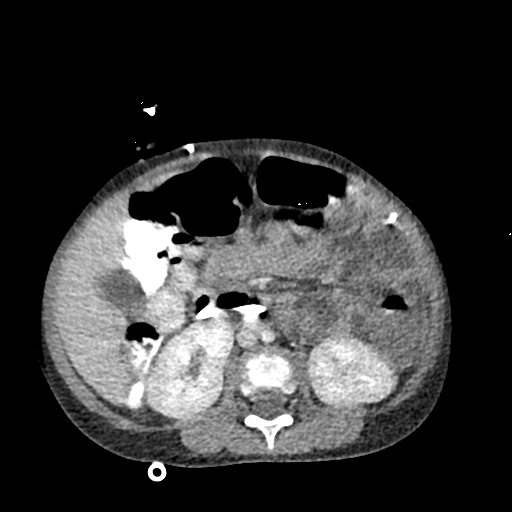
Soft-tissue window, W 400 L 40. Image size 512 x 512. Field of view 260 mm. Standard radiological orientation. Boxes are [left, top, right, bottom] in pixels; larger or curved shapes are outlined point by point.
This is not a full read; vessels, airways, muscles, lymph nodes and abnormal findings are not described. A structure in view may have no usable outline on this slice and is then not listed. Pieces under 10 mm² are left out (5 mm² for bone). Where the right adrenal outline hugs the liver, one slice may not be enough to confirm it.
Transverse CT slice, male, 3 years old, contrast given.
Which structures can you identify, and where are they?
| Organ or tissue | Where |
|---|---|
| Vertebral canal | [248, 388, 289, 419] |
| Liver | outline 127,190 119,263 96,275 89,285 94,297 123,316 119,360 125,397 122,401 112,402 93,389 71,363 58,331 55,294 64,263 77,239 108,203; outline 180,167 183,168 166,177 152,187 137,187 144,181 154,176; area 24.4 cm² |
| Gallbladder | [90, 267, 145, 316]; area 4.7 cm² |
| Duodenum | outline 201,285 236,286 264,294 271,303 273,323 260,329 235,329 227,319 220,316 207,317 190,323 187,316 188,305 193,294; area 7.7 cm² |
| Small bowel | outline 135,190 150,190 155,206 177,222 175,231 169,236 169,267 166,276 160,288 152,293 147,293 135,275 121,263 125,231 124,213 128,195; outline 243,165 253,171 252,191 259,205 265,209 324,209 334,198 346,193 351,179 399,219 421,267 425,291 387,289 365,322 362,340 348,333 333,332 318,338 310,346 298,345 280,334 274,326 270,298 275,293 311,295 312,291 302,283 278,276 252,275 232,284 201,284 198,269 208,250 234,238 243,224 244,208 238,199 245,180; area 63.8 cm² |
| Large bowel | outline 210,155 229,158 243,170 243,183 235,198 242,207 241,223 234,235 206,250 197,267 198,285 187,303 187,324 157,352 144,385 144,405 130,408 125,404 127,390 121,361 122,328 127,318 143,310 146,298 162,287 171,264 170,238 179,225 173,216 158,207 153,189 193,162; outline 265,154 294,156 332,166 346,176 347,187 341,195 332,197 324,207 315,209 267,207 260,202 254,189 259,160; outline 389,290 421,293 426,296 425,346 418,361 412,367 399,372 386,357 365,341 365,330 370,316; area 51.4 cm² |
| Right kidney | outline 214,317 226,320 234,334 223,365 223,382 218,398 201,413 187,418 169,417 154,410 146,401 145,389 158,353 186,327; area 16.4 cm² |
| Left kidney | outline 334,334 357,338 392,366 397,382 388,396 362,405 333,406 315,394 309,380 310,354 321,339; area 12.9 cm² |
| Bone | [241, 355, 292, 395]; outline 284,414 290,416 291,422 287,425 282,426 275,433 273,437 273,444 271,447 268,445 268,441 265,434 259,428 250,426 245,421 246,418 250,415 257,416 265,420 272,420 |
| Body surface (skin) | outline 246,137 303,142 337,154 377,178 419,218 443,258 453,293 454,344 447,379 433,409 415,430 396,443 372,453 326,461 176,467 156,472 91,440 74,425 56,400 40,366 35,346 34,311 40,280 60,238 83,206 110,178 141,155 156,148 |